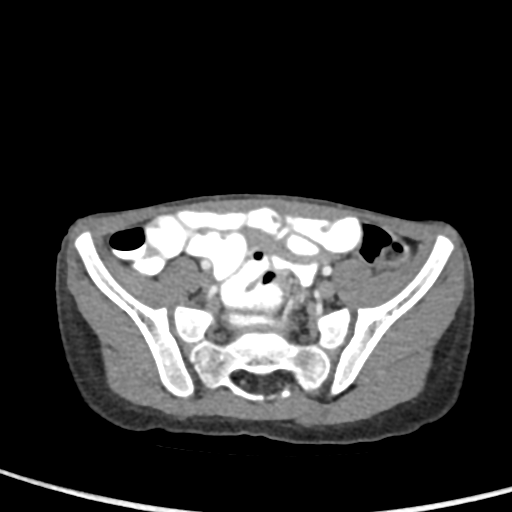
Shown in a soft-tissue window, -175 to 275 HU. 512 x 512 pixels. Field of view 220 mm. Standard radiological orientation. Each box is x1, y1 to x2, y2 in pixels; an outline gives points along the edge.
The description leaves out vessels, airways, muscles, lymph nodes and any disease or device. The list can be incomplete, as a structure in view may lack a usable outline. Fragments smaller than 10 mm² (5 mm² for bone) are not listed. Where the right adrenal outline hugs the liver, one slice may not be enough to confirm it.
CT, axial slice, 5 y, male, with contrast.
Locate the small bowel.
Outline [258, 207, 270, 207, 287, 215, 307, 218, 354, 217, 359, 221, 360, 239, 344, 258, 323, 263, 310, 288, 305, 289, 293, 281, 281, 306, 270, 313, 224, 307, 219, 284, 212, 275, 212, 263, 208, 259, 186, 254, 166, 259, 147, 239, 146, 223, 167, 212].
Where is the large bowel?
At x1=107 y1=225 x2=165 y2=276; x1=356 y1=220 x2=409 y2=269.
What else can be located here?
- Bone: outline [85, 232, 89, 233, 104, 267, 126, 292, 152, 309, 165, 308, 169, 332, 175, 340, 193, 386, 188, 395, 176, 395, 166, 387, 160, 378, 151, 350, 136, 323, 97, 286, 90, 276, 75, 245, 76, 239]; x1=174 y1=306 x2=212 y2=342; outline [246, 333, 275, 333, 290, 345, 300, 348, 317, 347, 329, 361, 325, 378, 318, 386, 306, 389, 291, 369, 278, 368, 257, 373, 237, 368, 228, 373, 227, 377, 232, 384, 248, 394, 261, 396, 262, 399, 250, 399, 236, 394, 227, 385, 212, 387, 205, 383, 195, 367, 196, 363, 190, 358, 194, 347, 206, 341, 224, 348]; x1=230 y1=314 x2=273 y2=325; x1=282 y1=391 x2=289 y2=396; x1=318 y1=308 x2=349 y2=348; outline [440, 235, 447, 238, 453, 248, 434, 282, 384, 332, 354, 379, 345, 388, 333, 393, 336, 369, 342, 352, 354, 335, 358, 309, 379, 306, 400, 293, 419, 273]
- Body surface (skin): outline [230, 193, 318, 198, 381, 216, 436, 220, 459, 234, 473, 271, 475, 319, 464, 382, 457, 400, 443, 416, 411, 433, 388, 439, 353, 445, 309, 446, 248, 436, 129, 430, 108, 422, 89, 407, 68, 370, 56, 318, 56, 261, 66, 232, 76, 221, 92, 214]